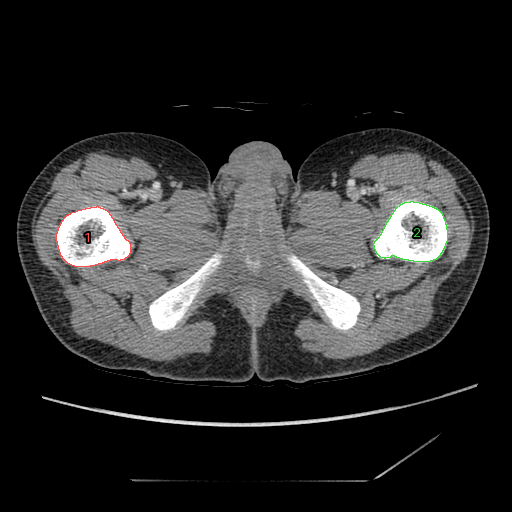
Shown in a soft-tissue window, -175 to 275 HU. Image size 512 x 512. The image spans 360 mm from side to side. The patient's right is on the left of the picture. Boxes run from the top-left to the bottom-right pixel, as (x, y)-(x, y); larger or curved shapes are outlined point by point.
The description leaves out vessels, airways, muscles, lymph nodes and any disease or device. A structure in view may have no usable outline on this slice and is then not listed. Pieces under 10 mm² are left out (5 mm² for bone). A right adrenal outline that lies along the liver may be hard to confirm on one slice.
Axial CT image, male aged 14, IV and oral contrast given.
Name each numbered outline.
1: right proximal femur
2: left proximal femur
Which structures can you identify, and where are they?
- Right proximal femur: outline (96, 206) (109, 212) (124, 237) (129, 241) (130, 253) (120, 260) (111, 259) (90, 266) (71, 265) (60, 255) (56, 241) (58, 227) (63, 218) (71, 212); about 16.8 cm² on this slice
- Left proximal femur: outline (410, 201) (432, 206) (443, 215) (447, 229) (447, 241) (436, 259) (413, 261) (393, 255) (384, 258) (380, 257) (374, 249) (374, 241) (395, 208); about 17.0 cm² on this slice
- Other bones: outline (217, 253) (224, 256) (220, 262) (210, 268) (209, 272) (199, 283) (199, 289) (180, 319) (172, 328) (164, 330) (156, 328) (152, 323) (149, 313) (149, 307) (152, 303) (166, 292) (187, 280); outline (293, 256) (320, 279) (349, 294) (359, 303) (360, 310) (356, 316) (355, 323) (351, 327) (340, 329) (331, 322) (330, 318) (310, 291) (308, 285) (291, 265) (289, 259)
- Outer skin contour: outline (373, 128) (414, 132) (448, 150) (476, 179) (487, 205) (489, 236) (481, 271) (457, 321) (430, 349) (397, 363) (348, 377) (301, 383) (260, 379) (237, 383) (184, 382) (91, 363) (66, 348) (42, 317) (18, 254) (18, 214) (28, 188) (39, 173) (72, 144) (116, 132) (152, 134) (181, 144) (208, 168) (216, 170) (239, 146) (260, 141) (274, 146) (290, 165) (296, 167) (326, 142) (344, 134)